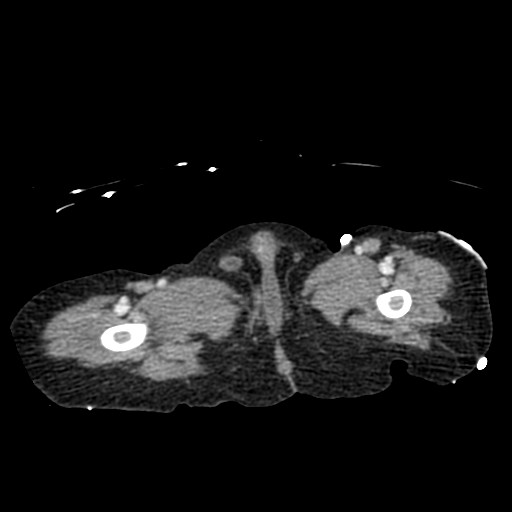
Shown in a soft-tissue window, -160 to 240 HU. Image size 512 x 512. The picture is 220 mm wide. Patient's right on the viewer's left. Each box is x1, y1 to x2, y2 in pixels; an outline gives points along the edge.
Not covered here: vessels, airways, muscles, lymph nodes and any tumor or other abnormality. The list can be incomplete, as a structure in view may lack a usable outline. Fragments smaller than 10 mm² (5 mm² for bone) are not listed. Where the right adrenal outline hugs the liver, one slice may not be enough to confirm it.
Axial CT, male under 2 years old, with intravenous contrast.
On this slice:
Gonad: x1=219 y1=255 x2=242 y2=271
Upper right femur: x1=101 y1=322 x2=150 y2=350
Upper left femur: x1=376 y1=289 x2=411 y2=318
Body surface (skin): outline [255, 222, 288, 224, 325, 240, 337, 240, 367, 226, 437, 231, 460, 239, 477, 253, 486, 273, 492, 331, 484, 360, 470, 373, 445, 383, 399, 373, 380, 390, 356, 397, 297, 396, 263, 406, 220, 404, 160, 412, 69, 407, 53, 401, 37, 386, 14, 336, 16, 316, 33, 296, 54, 284, 97, 272, 158, 270, 190, 257, 229, 230]